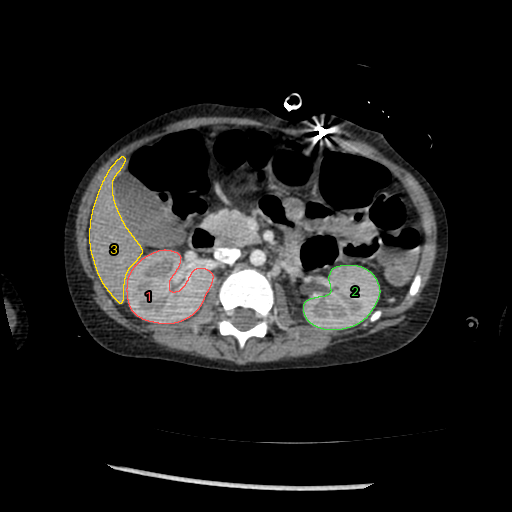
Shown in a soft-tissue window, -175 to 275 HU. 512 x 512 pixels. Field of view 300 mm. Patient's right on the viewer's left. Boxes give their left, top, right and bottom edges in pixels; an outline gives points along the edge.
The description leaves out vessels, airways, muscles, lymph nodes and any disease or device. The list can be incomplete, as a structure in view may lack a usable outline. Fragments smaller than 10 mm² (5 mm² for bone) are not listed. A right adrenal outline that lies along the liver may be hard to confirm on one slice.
CT, axial slice, 6-year-old female, IV and oral contrast given.
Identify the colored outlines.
1: right kidney
2: left kidney
3: liver
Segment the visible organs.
- Liver: outline (121, 156) (125, 158) (125, 161) (112, 181) (113, 199) (121, 219) (140, 245) (142, 253) (125, 275) (123, 300) (119, 303) (104, 286) (97, 273) (90, 250) (89, 228) (92, 209) (102, 181) (110, 167); about 13.3 cm² on this slice
- Gallbladder: outline (123, 171) (143, 184) (180, 223) (187, 234) (186, 240) (182, 244) (149, 245) (142, 242) (133, 233) (122, 216) (114, 191) (116, 178); about 10.7 cm² on this slice
- Large intestine: outline (183, 128) (196, 128) (202, 132) (210, 159) (209, 177) (212, 184) (207, 196) (207, 212) (189, 225) (184, 224) (126, 167) (128, 156) (134, 150) (155, 142) (170, 130); left=212, top=128, right=272, bottom=169; outline (326, 151) (345, 152) (376, 160) (390, 169) (392, 181) (388, 186) (380, 189) (364, 207) (347, 210) (330, 207) (320, 199) (317, 193) (320, 161); left=376, top=225, right=421, bottom=288; about 44.6 cm² on this slice
- Right kidney: outline (164, 249) (177, 252) (181, 257) (179, 266) (169, 281) (171, 291) (178, 291) (196, 268) (205, 268) (213, 275) (211, 285) (199, 308) (189, 317) (174, 323) (158, 323) (142, 319) (131, 310) (127, 299) (127, 279) (133, 267) (145, 256); about 15.0 cm² on this slice
- Duodenum: left=188, top=226, right=224, bottom=251; about 2.3 cm² on this slice
- Pancreas: left=201, top=211, right=261, bottom=247; about 4.7 cm² on this slice
- Spinal canal: left=232, top=308, right=256, bottom=330
- Stomach: left=251, top=169, right=267, bottom=189; left=270, top=143, right=319, bottom=189; about 7.0 cm² on this slice
- Small intestine: outline (386, 191) (404, 194) (409, 210) (407, 221) (395, 232) (380, 232) (377, 235) (379, 245) (367, 261) (337, 261) (314, 274) (284, 260) (282, 232) (267, 221) (256, 206) (259, 196) (269, 192) (281, 198) (294, 196) (317, 202) (331, 210) (350, 212) (368, 208) (380, 193); about 26.3 cm² on this slice
- Left kidney: outline (340, 265) (357, 265) (370, 271) (379, 285) (379, 296) (370, 313) (359, 323) (342, 329) (323, 329) (306, 319) (303, 304) (310, 298) (324, 296) (330, 292) (328, 276) (332, 268); about 11.9 cm² on this slice
- Skeleton: outline (223, 321) (228, 321) (236, 329) (240, 331) (247, 331) (258, 324) (264, 322) (266, 326) (266, 331) (262, 337) (253, 335) (248, 337) (242, 346) (239, 340) (234, 335) (223, 335) (220, 332) (219, 326) (220, 323); left=220, top=270, right=272, bottom=316; left=371, top=311, right=380, bottom=320; left=410, top=276, right=420, bottom=295
- Outer skin contour: outline (4, 288) (12, 290) (17, 295) (25, 311) (25, 315) (27, 318) (27, 327) (22, 335) (16, 334) (10, 323) (4, 299) (1, 295) (1, 290); outline (194, 104) (259, 108) (287, 119) (340, 118) (382, 136) (427, 181) (445, 213) (447, 255) (431, 316) (412, 340) (384, 355) (354, 363) (305, 369) (226, 371) (165, 359) (121, 355) (101, 345) (88, 332) (70, 295) (64, 268) (64, 228) (74, 193) (86, 171) (117, 140) (153, 118)